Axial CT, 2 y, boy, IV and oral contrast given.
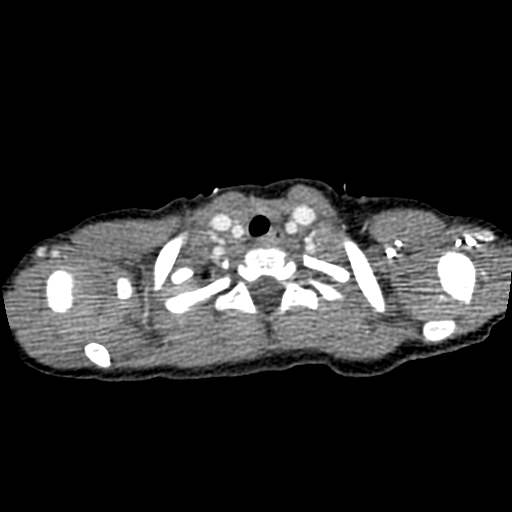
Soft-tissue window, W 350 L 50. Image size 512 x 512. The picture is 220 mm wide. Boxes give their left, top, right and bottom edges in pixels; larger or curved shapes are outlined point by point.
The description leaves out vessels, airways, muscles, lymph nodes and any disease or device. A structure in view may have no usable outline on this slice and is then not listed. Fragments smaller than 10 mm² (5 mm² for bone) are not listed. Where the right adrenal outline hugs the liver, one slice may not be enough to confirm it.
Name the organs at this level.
Vertebral canal and esophagus.
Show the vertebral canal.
Outline (263, 278) (274, 279) (278, 281) (282, 286) (281, 299) (278, 304) (273, 307) (266, 308) (258, 306) (253, 301) (250, 295) (250, 288) (252, 284) (255, 281).
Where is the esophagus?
At left=255, top=224, right=284, bottom=244.
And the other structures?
- Bone: outline (57, 271) (63, 271) (67, 273) (70, 275) (72, 281) (70, 294) (72, 297) (71, 304) (65, 311) (55, 311) (49, 305) (48, 301) (47, 281) (50, 276); left=85, top=343, right=109, bottom=366; left=117, top=278, right=131, bottom=298; outline (180, 237) (181, 243) (174, 262) (160, 287) (158, 289) (155, 289) (154, 273) (155, 264) (158, 256) (165, 245) (172, 240); outline (226, 277) (229, 279) (229, 283) (226, 287) (193, 303) (186, 310) (180, 313) (173, 312) (166, 306) (166, 302) (170, 298) (181, 293) (203, 288) (216, 280); left=171, top=268, right=192, bottom=283; outline (241, 282) (245, 286) (255, 310) (253, 312) (248, 312) (237, 308) (218, 308) (216, 306) (217, 300) (221, 296) (224, 296) (229, 293); outline (272, 248) (284, 253) (284, 266) (289, 262) (292, 262) (294, 264) (294, 271) (289, 277) (285, 279) (278, 279) (273, 275) (263, 273) (255, 279) (248, 280) (239, 273) (238, 267) (240, 265) (244, 267) (247, 266) (245, 260) (246, 255) (249, 252) (253, 250) (268, 250); outline (289, 283) (294, 283) (305, 290) (313, 292) (317, 298) (317, 306) (315, 308) (312, 308) (307, 305) (296, 304) (290, 305) (286, 309) (282, 310) (282, 298) (287, 288) (287, 284); left=303, top=255, right=349, bottom=282; left=311, top=281, right=340, bottom=299; outline (347, 241) (354, 244) (366, 259) (381, 294) (383, 301) (382, 311) (377, 310) (371, 304) (359, 286) (344, 244); left=424, top=321, right=454, bottom=340; outline (448, 252) (453, 252) (465, 256) (473, 266) (474, 284) (471, 297) (468, 302) (452, 296) (443, 288) (440, 281) (438, 274) (438, 264) (440, 258)
- Body surface (skin): outline (289, 178) (313, 179) (354, 194) (410, 198) (446, 212) (485, 220) (510, 232) (509, 306) (491, 331) (476, 343) (367, 377) (352, 377) (320, 367) (302, 366) (223, 378) (102, 381) (51, 375) (34, 368) (22, 356) (1, 304) (0, 290) (1, 283) (14, 266) (38, 242) (103, 212) (156, 206) (225, 186)